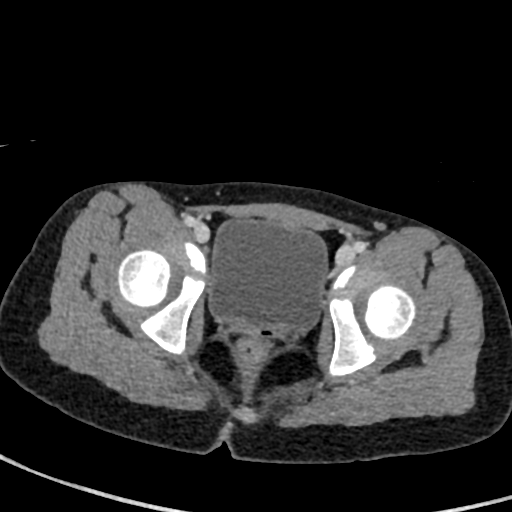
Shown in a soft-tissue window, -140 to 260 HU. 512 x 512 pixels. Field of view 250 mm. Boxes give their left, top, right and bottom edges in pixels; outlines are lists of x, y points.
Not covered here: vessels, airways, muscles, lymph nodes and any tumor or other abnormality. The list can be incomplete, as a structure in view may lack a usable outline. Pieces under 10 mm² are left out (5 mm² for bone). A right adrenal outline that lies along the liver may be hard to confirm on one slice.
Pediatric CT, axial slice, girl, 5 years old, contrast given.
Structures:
Urinary bladder: outline (231, 220) (282, 223) (309, 230) (321, 238) (327, 270) (321, 287) (319, 315) (313, 325) (252, 326) (233, 323) (212, 314) (209, 296) (215, 237) (219, 227); 26.8 cm². Rectum: left=235, top=337, right=271, bottom=383; 2.6 cm². Uterus and cervix at left=244, top=328, right=281, bottom=338. Right proximal femur at left=118, top=251, right=169, bottom=305; 5.6 cm². Left proximal femur: left=365, top=286, right=414, bottom=338; 4.9 cm². The other bones are at outline (186, 276) (195, 280) (201, 280) (204, 286) (187, 318) (184, 348) (180, 353) (174, 353) (163, 348) (151, 338) (142, 329) (141, 325) (180, 295) (183, 280); left=185, top=243, right=205, bottom=272; left=330, top=299, right=375, bottom=375; left=334, top=266, right=355, bottom=288. Skin surface at outline (135, 180) (184, 184) (266, 182) (313, 188) (407, 216) (462, 243) (485, 263) (510, 304) (510, 421) (487, 438) (450, 451) (352, 463) (293, 465) (245, 461) (219, 451) (186, 453) (140, 443) (82, 423) (37, 399) (1, 374) (1, 290) (45, 222) (63, 202) (91, 186).